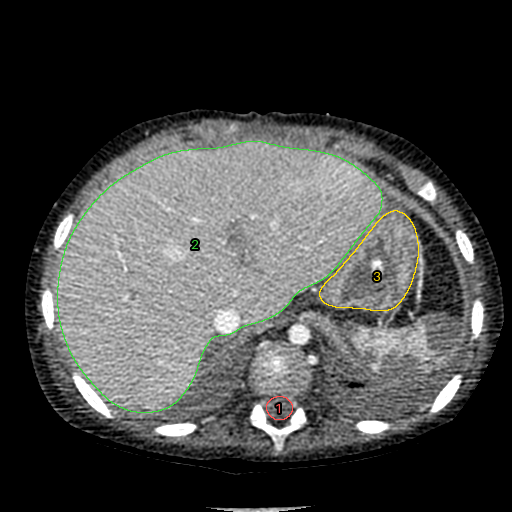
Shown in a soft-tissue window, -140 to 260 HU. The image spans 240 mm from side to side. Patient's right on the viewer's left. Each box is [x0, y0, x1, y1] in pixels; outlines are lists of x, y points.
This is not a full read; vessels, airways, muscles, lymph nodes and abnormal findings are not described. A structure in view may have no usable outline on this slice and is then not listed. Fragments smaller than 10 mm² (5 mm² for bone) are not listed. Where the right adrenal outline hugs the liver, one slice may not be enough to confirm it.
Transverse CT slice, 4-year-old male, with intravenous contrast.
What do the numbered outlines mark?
1: spinal canal
2: liver
3: stomach
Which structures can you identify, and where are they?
[{"structure": "spinal canal", "location": ["outline 276,396 286,397 292,404 291,413 284,419 274,419 268,414 266,410 267,402 271,398"]},
{"structure": "liver", "location": ["outline 245,141 315,150 348,161 379,187 382,197 379,213 338,265 323,279 300,290 281,311 230,334 213,337 201,355 191,383 175,403 152,412 119,407 102,395 79,368 60,326 57,286 70,235 100,194 143,164 171,152 216,148"]},
{"structure": "spleen", "location": ["outline 436,311 449,313 460,319 461,337 451,356 423,376 406,380 380,377 367,367 353,343 352,330 357,324 393,328"]},
{"structure": "stomach", "location": ["outline 393,210 404,213 410,219 418,242 415,272 404,297 388,310 335,307 324,303 319,296 321,287 375,223"]},
{"structure": "skeleton", "location": ["[42, 291, 53, 327]", "[54, 216, 71, 247]", "outline 75,375 79,376 97,394 109,411 108,417 89,404 78,389 74,381", "[157, 423, 194, 436]", "outline 255,406 261,407 265,414 266,422 278,430 289,426 291,424 292,416 300,408 303,411 305,420 298,428 285,435 283,439 283,447 277,450 274,447 274,441 272,436 252,422 251,415", "[358, 420, 387, 433]", "[419, 183, 435, 199]", "[432, 376, 459, 411]", "[456, 231, 473, 261]", "[472, 302, 483, 335]"]},
{"structure": "outer skin contour", "location": ["outline 197,109 304,112 356,120 411,142 451,180 472,209 489,242 499,273 503,310 497,338 485,367 468,397 450,419 413,439 374,451 313,461 256,463 186,459 143,451 82,431 52,407 34,371 24,311 28,265 42,224 69,182 108,141 141,122"]}]